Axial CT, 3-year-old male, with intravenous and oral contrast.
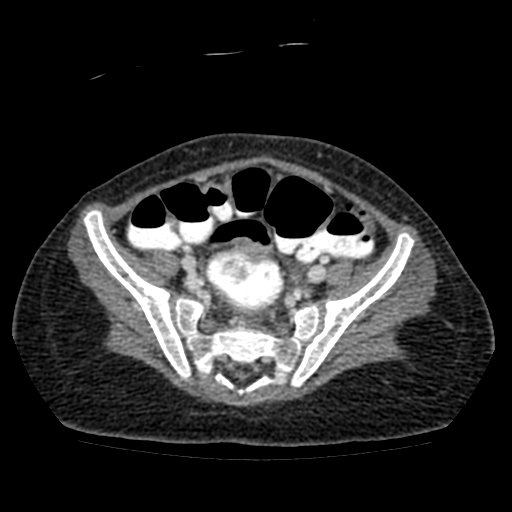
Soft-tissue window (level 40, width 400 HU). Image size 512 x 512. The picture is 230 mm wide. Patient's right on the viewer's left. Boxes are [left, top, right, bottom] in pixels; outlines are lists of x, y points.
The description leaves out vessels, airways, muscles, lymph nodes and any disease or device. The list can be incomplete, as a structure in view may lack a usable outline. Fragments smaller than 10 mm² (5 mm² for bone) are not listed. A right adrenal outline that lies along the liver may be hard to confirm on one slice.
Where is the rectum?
At [229, 257, 283, 313].
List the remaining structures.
Small bowel: outline 339,196 345,197 353,201 370,213 376,228 375,238 366,222 359,215 349,209 340,209 336,206 337,199
Large bowel: outline 250,165 297,174 318,185 333,198 337,212 351,212 364,223 373,240 373,253 362,259 346,259 325,252 305,263 279,251 272,231 273,253 258,258 223,293 206,279 204,272 210,254 232,249 235,246 232,243 213,248 207,240 200,245 182,243 172,251 138,249 128,244 126,228 129,214 150,193 181,181 206,184
Bone: outline 93,211 100,214 107,237 127,265 144,281 169,294 167,304 170,319 179,337 189,368 189,374 186,377 178,372 166,356 138,301 104,265 97,254 84,221 86,216; outline 180,299 191,300 202,306 202,312 195,323 206,337 240,329 273,338 293,334 296,332 295,313 313,306 317,309 318,321 314,332 305,340 291,367 284,373 283,382 267,383 247,391 248,387 264,376 269,379 274,376 278,363 270,360 265,371 243,379 231,375 224,364 215,358 208,372 200,370 178,325 176,303; [216, 374, 232, 387]; [236, 389, 243, 395]; outline 404,233 413,243 396,280 348,324 315,370 299,385 293,385 294,374 302,362 306,348 323,331 327,313 326,303 349,297 365,286 385,265 396,246 398,237
Body surface (skin): outline 230,132 300,136 343,148 370,162 399,184 440,229 479,290 493,327 493,344 483,371 465,401 444,425 401,439 317,447 180,445 87,434 66,424 48,404 25,365 13,330 18,292 40,245 82,196 106,180 174,145 201,136